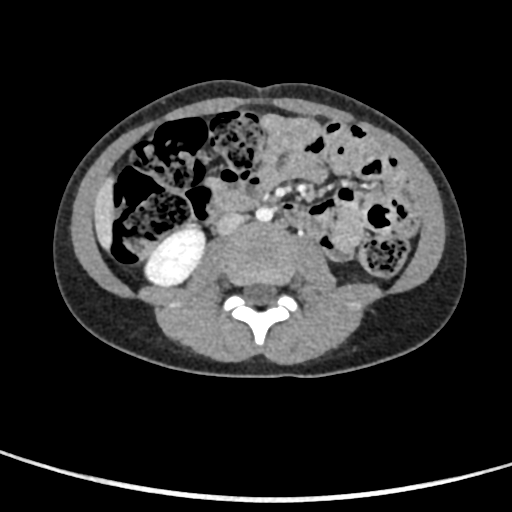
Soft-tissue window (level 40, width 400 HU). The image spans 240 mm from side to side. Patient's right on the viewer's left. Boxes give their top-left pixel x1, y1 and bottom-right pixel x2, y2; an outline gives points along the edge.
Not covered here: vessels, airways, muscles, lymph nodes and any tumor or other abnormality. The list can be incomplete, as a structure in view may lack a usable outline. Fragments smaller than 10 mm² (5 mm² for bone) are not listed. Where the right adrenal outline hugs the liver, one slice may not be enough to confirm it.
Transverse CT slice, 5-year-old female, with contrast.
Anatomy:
[{"structure": "liver", "location": ["outline [110, 175, 113, 176, 110, 185, 112, 215, 110, 223, 109, 246, 105, 249, 98, 240, 94, 219, 94, 208, 98, 192, 105, 179]"]},
{"structure": "small intestine", "location": ["outline [266, 114, 313, 117, 320, 122, 344, 119, 370, 130, 391, 149, 409, 174, 419, 203, 419, 230, 413, 236, 376, 231, 358, 243, 352, 261, 339, 262, 329, 258, 314, 235, 285, 218, 280, 205, 286, 200, 313, 204, 334, 194, 341, 185, 370, 192, 384, 183, 381, 179, 365, 180, 342, 175, 333, 175, 319, 185, 303, 179, 285, 180, 273, 187, 251, 211, 216, 211, 213, 207, 215, 190, 206, 182, 207, 179, 225, 169, 236, 175, 258, 171, 269, 138, 269, 130, 264, 123]"]},
{"structure": "large intestine", "location": ["outline [226, 109, 254, 110, 261, 114, 267, 136, 255, 170, 239, 172, 222, 159, 210, 161, 204, 184, 212, 191, 209, 205, 215, 215, 214, 222, 174, 229, 138, 265, 118, 263, 109, 253, 114, 223, 113, 184, 130, 149, 165, 120]", "outline [377, 234, 407, 238, 411, 242, 409, 255, 400, 269, 392, 277, 370, 274, 363, 268, 360, 262, 358, 252, 361, 243, 365, 239]"]},
{"structure": "right kidney", "location": ["outline [187, 228, 199, 229, 205, 236, 204, 249, 197, 265, 190, 275, 177, 285, 163, 286, 153, 283, 144, 274, 146, 262, 159, 244, 168, 236]"]},
{"structure": "bones", "location": ["outline [234, 296, 242, 299, 244, 306, 252, 309, 257, 313, 263, 313, 271, 308, 277, 307, 279, 305, 278, 300, 284, 296, 291, 298, 294, 301, 296, 307, 294, 310, 289, 309, 287, 311, 289, 315, 285, 319, 274, 322, 267, 329, 263, 342, 258, 344, 255, 341, 254, 333, 251, 327, 245, 321, 237, 319, 232, 315, 232, 312, 235, 309, 225, 309, 224, 306, 226, 301]"]},
{"structure": "skin surface", "location": ["outline [211, 80, 252, 84, 307, 83, 329, 88, 389, 117, 428, 151, 455, 197, 463, 225, 466, 261, 459, 300, 434, 336, 399, 357, 345, 373, 321, 377, 220, 377, 170, 369, 124, 353, 97, 338, 75, 318, 60, 292, 53, 259, 58, 208, 72, 174, 94, 144, 123, 119, 169, 93]"]}]